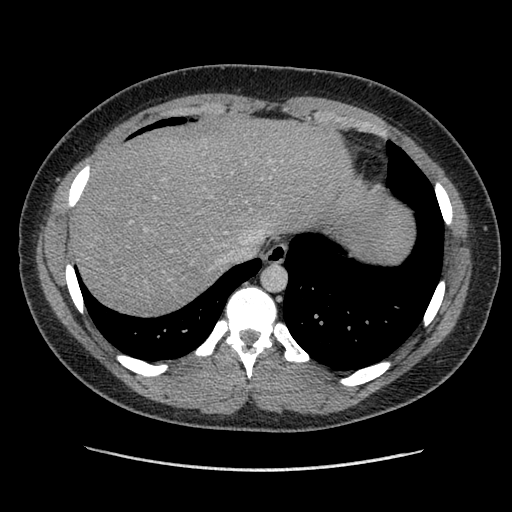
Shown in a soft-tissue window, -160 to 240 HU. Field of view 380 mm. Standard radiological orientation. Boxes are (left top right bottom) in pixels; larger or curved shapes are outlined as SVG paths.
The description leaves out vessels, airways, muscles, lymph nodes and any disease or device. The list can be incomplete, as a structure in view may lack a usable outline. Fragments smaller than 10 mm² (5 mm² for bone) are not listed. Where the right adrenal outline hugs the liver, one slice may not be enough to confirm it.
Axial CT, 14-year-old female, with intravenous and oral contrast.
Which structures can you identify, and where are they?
Spinal canal: (241 330 257 344). The right lung is at outline M251 260L255 262V273L227 296L207 336L196 347L178 357L141 359L119 349L96 326L82 294L84 287L101 305L118 314L134 318H159L181 310L229 270Z; (159 118 180 125). Left lung at outline M388 142L409 157L433 189L443 221L441 270L423 315L401 343L373 363L356 369H339L312 357L292 336L284 319V296L288 286V270L284 262L290 243L302 234L320 236L336 246L347 260L370 268H398L410 257L418 239V221L415 209L386 182L390 159L386 147Z. The esophagus is at (264 244 286 263). Liver at outline M222 119L296 121L339 133L357 177L387 191L409 210L415 222L410 252L401 261L377 265L347 253L316 234L275 233L262 244L255 256L231 265L194 298L172 310L156 315H130L101 301L78 272L70 231L76 206L100 164L113 149L153 130L180 123Z. Skeleton: outline M69 265L73 269L81 294V311L77 308L74 303L66 282L65 272L66 267Z; outline M85 167L89 168L88 179L77 201L73 205H70L69 190L71 184L76 176Z; outline M119 356H126L154 366L165 365L166 368L157 375L145 376L123 365L118 359Z; outline M245 288H256L271 299L275 309L271 327L273 329L277 324L284 326L293 340L308 355L306 360H287L284 355L286 348L272 330L269 335L271 345L264 347L256 355L249 377L238 353L226 341L230 335L228 328L216 342L211 353L206 355L196 353L218 322L222 320L229 322L228 303L235 293Z with a hole M246 328L261 333L253 344L256 349L254 354L244 353L241 350L243 342L238 332Z; outline M385 362L388 364L387 368L381 374L373 379L353 386L346 385L342 382L343 379L348 378L359 370Z; outline M441 282L444 284V293L441 303L431 321L428 324H426L424 319L426 310L430 304L436 288Z; outline M436 184H439L445 190L449 199L452 208L451 220L449 223L446 222L442 215L440 205L436 196Z. The outer skin contour is at outline M214 64L310 68L373 80L400 92L427 110L449 131L472 162L485 186L497 221L501 248L499 279L487 320L474 347L460 366L427 394L386 413L318 431L265 433L186 427L139 415L103 398L76 378L42 337L24 296L18 263L20 214L40 165L78 120L115 93L165 72Z.